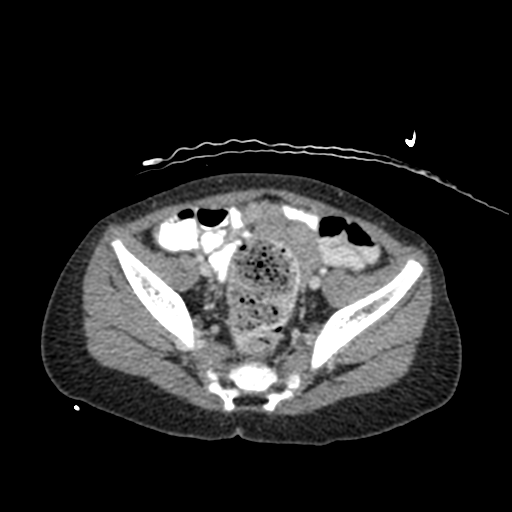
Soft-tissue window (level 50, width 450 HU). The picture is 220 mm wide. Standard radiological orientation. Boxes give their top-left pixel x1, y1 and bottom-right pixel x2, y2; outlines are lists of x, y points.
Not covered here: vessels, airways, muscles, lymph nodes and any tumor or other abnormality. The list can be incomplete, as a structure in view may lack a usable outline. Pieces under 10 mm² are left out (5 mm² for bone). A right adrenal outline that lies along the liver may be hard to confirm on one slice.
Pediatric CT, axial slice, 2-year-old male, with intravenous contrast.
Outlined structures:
The large intestine is at outline [183, 206, 191, 206, 194, 209, 195, 219, 201, 233, 198, 248, 194, 251, 185, 252, 173, 252, 160, 248, 156, 244, 153, 235, 156, 224, 165, 215]. Small intestine: outline [261, 199, 274, 199, 317, 213, 354, 218, 378, 241, 379, 258, 357, 273, 344, 267, 320, 265, 310, 276, 303, 294, 301, 265, 292, 248, 276, 237, 251, 234, 236, 244, 225, 282, 220, 285, 200, 246, 202, 231, 194, 206, 217, 208]. The rectum is at outline [251, 236, 265, 236, 282, 243, 292, 252, 299, 266, 298, 288, 289, 319, 276, 349, 267, 358, 239, 353, 227, 323, 229, 309, 225, 287, 230, 264, 238, 244]. The bones are at outline [117, 239, 181, 298, 194, 329, 194, 346, 192, 348, 184, 348, 179, 339, 151, 314, 134, 292, 112, 245, 112, 242]; x1=208 y1=381 x2=237 y2=410; outline [254, 364, 258, 368, 265, 367, 269, 369, 276, 377, 275, 381, 272, 382, 264, 390, 245, 390, 239, 387, 235, 381, 230, 377, 230, 374, 233, 370, 245, 365]; x1=264 y1=390 x2=292 y2=410; x1=288 y1=375 x2=299 y2=388; outline [411, 259, 417, 262, 422, 270, 398, 301, 321, 365, 312, 367, 315, 341, 328, 320, 338, 310, 389, 283]. Skin surface: outline [237, 171, 290, 173, 327, 182, 382, 210, 418, 234, 431, 247, 443, 272, 461, 343, 459, 378, 445, 402, 412, 421, 376, 435, 302, 445, 171, 435, 80, 402, 55, 385, 42, 358, 42, 325, 55, 284, 87, 233, 109, 214, 158, 192, 199, 177].